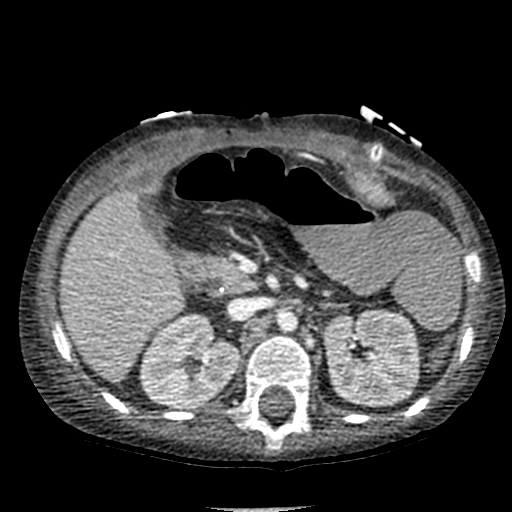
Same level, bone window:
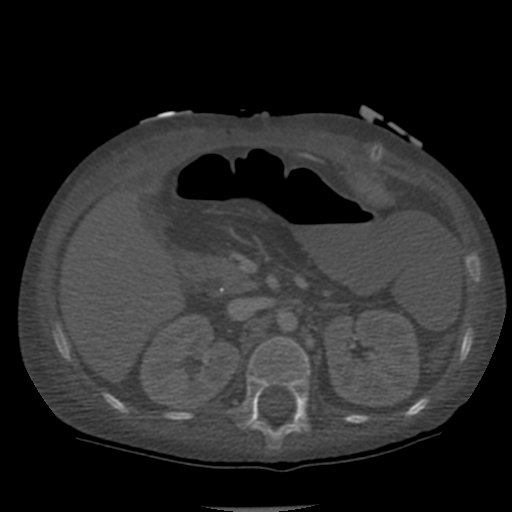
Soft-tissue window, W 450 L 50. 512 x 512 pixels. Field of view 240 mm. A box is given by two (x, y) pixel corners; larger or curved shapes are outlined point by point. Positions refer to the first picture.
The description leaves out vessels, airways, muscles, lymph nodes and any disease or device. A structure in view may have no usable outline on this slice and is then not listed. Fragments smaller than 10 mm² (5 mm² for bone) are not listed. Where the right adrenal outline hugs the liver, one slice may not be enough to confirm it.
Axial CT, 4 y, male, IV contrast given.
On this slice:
[{"structure": "liver", "location": ["outline (149, 182) (155, 183) (158, 189) (153, 193) (136, 195) (135, 215) (150, 235) (165, 244) (185, 304) (174, 316) (152, 330) (126, 375) (118, 381) (110, 381) (86, 363) (68, 331) (59, 298) (61, 267) (74, 231) (97, 202) (120, 188)"]},
{"structure": "gallbladder", "location": ["(136, 198)-(163, 235)"]},
{"structure": "right kidney", "location": ["outline (189, 313) (204, 316) (216, 337) (238, 349) (239, 361) (225, 386) (205, 403) (192, 408) (166, 407) (153, 402) (143, 391) (139, 379) (140, 365) (153, 339) (174, 320)"]},
{"structure": "large bowel", "location": ["outline (255, 146) (275, 152) (288, 165) (299, 163) (315, 169) (340, 191) (380, 216) (397, 210) (418, 210) (431, 215) (454, 234) (459, 241) (462, 262) (462, 299) (454, 323) (443, 331) (430, 331) (395, 300) (390, 285) (363, 296) (333, 280) (313, 262) (287, 224) (258, 203) (239, 199) (215, 203) (188, 201) (178, 197) (169, 187) (172, 174) (198, 154) (214, 151) (236, 156)"]},
{"structure": "duodenum", "location": ["(177, 250)-(206, 283)"]},
{"structure": "pancreas", "location": ["(208, 256)-(249, 293)"]},
{"structure": "vertebral canal", "location": ["(260, 388)-(292, 416)"]},
{"structure": "left kidney", "location": ["outline (372, 310) (401, 314) (411, 323) (417, 337) (419, 374) (413, 391) (409, 397) (388, 406) (364, 406) (341, 398) (329, 376) (324, 345) (327, 324) (338, 316) (354, 318)"]},
{"structure": "stomach", "location": ["(343, 159)-(395, 208)"]},
{"structure": "spleen", "location": ["outline (446, 334) (450, 334) (452, 336) (446, 355) (440, 364) (436, 367) (431, 368) (428, 366) (428, 357) (436, 343)"]},
{"structure": "bone", "location": ["(54, 325)-(69, 359)", "(103, 393)-(127, 412)", "(165, 412)-(191, 419)", "outline (277, 336) (294, 341) (308, 360) (310, 372) (307, 376) (305, 413) (309, 427) (300, 432) (291, 431) (281, 439) (279, 447) (271, 448) (261, 430) (239, 426) (228, 412) (239, 408) (246, 399) (246, 371) (252, 355) (261, 344) with a hole (273, 383) (285, 385) (296, 403) (292, 421) (275, 431) (258, 418) (257, 410) (259, 395) (264, 388)", "(345, 414)-(367, 423)", "(405, 398)-(428, 416)", "(460, 328)-(472, 360)", "(465, 254)-(479, 281)"]},
{"structure": "body surface (skin)", "location": ["outline (194, 112) (229, 116) (349, 114) (366, 126) (393, 133) (413, 149) (422, 147) (464, 187) (480, 210) (493, 238) (507, 300) (497, 338) (479, 379) (465, 400) (444, 421) (411, 437) (347, 455) (289, 462) (206, 461) (91, 435) (64, 421) (50, 407) (28, 371) (18, 329) (23, 271) (40, 221) (69, 175) (100, 146) (140, 122) (172, 119)"]}]